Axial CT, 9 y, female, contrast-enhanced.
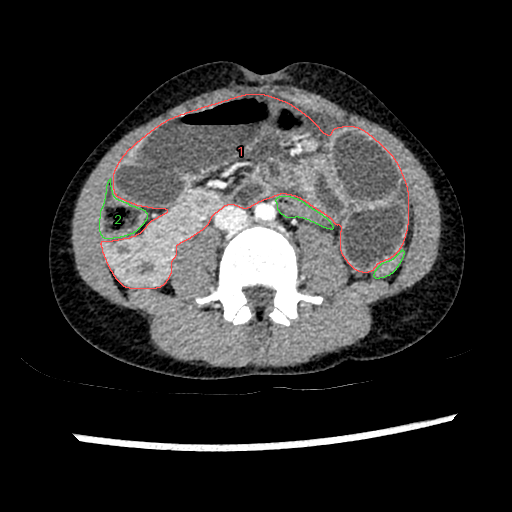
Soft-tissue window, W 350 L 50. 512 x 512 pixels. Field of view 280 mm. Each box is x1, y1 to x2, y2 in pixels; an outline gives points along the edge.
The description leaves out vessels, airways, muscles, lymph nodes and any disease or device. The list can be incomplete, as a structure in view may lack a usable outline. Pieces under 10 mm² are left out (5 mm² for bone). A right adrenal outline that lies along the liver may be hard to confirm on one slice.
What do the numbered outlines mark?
1: small bowel
2: large bowel
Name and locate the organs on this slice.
| Structure | Location |
|---|---|
| Small bowel | outline [245, 94, 264, 94, 285, 101, 328, 135, 334, 128, 354, 126, 378, 141, 397, 162, 407, 186, 408, 224, 401, 247, 373, 270, 358, 271, 341, 253, 341, 227, 299, 197, 281, 193, 247, 208, 225, 205, 202, 230, 176, 246, 171, 273, 160, 287, 123, 286, 106, 262, 101, 241, 134, 236, 167, 210, 136, 205, 116, 196, 113, 173, 118, 162, 129, 148, 166, 120]; area 100.3 cm² |
| Large bowel | outline [110, 178, 110, 185, 113, 195, 119, 200, 145, 210, 147, 213, 147, 218, 144, 223, 133, 233, 120, 237, 104, 238, 99, 231, 99, 218, 100, 210, 105, 198, 106, 185]; outline [279, 196, 290, 196, 301, 200, 326, 217, 332, 224, 333, 228, 330, 229, 323, 227, 302, 217, 284, 216, 277, 209, 275, 199]; outline [402, 249, 404, 251, 404, 254, 396, 269, 389, 275, 375, 278, 373, 274, 376, 268, 381, 263, 392, 259]; area 8.8 cm² |
| Bone | outline [253, 227, 268, 228, 286, 239, 296, 258, 296, 291, 322, 299, 320, 303, 300, 299, 296, 304, 297, 316, 287, 319, 289, 325, 271, 318, 276, 290, 267, 284, 255, 283, 242, 287, 246, 299, 244, 304, 251, 316, 240, 324, 234, 324, 224, 317, 223, 304, 219, 299, 200, 304, 196, 301, 217, 290, 220, 263, 227, 245] |
| Body surface (skin) | outline [211, 62, 230, 62, 257, 72, 270, 72, 300, 62, 336, 68, 377, 96, 435, 159, 459, 205, 464, 232, 464, 263, 459, 288, 450, 308, 425, 336, 392, 355, 349, 362, 315, 373, 188, 379, 120, 361, 91, 345, 68, 323, 56, 301, 49, 269, 50, 233, 66, 188, 91, 152, 152, 91, 181, 72] |